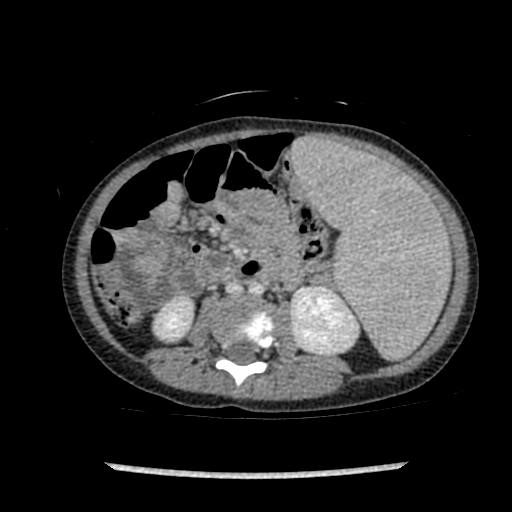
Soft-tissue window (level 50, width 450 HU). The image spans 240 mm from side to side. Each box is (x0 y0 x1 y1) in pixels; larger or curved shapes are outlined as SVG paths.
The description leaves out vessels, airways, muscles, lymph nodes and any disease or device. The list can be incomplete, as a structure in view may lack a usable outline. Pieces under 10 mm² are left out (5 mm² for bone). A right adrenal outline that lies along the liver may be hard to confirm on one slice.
Pediatric CT, axial slice, 2 y, male, IV contrast given.
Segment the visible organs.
Large intestine: outline M145 166L167 179L171 189L166 201L145 221L115 234L121 281L142 314L141 323L128 330L109 316L98 298L89 269L88 244L94 224L110 196L124 180Z; outline M280 130L295 133L287 149L293 174L304 198L328 231L326 264L333 282L332 287L308 280L300 255L301 236L292 217L290 197L283 177V165L280 164L269 174L265 173L253 165L234 143V140L241 136Z. Small intestine at outline M211 142H228L283 193L298 234V258L305 278L290 290L248 278L210 283L198 295H176L145 312L122 277L118 237L147 222L172 195L171 180L150 162L176 150Z. The right kidney is at (151 296 195 344). The left kidney is at outline M303 286H320L333 291L353 313L359 324V335L348 350L326 356L309 353L297 345L290 320V298L295 290Z. The spleen is at outline M300 137L334 141L388 162L426 193L443 220L451 254L445 298L422 342L400 359L391 361L382 356L335 281L333 261L341 230L323 217L296 175L291 149Z. The skeleton is at outline M222 359L228 360L240 366L248 365L254 362H262L266 366L262 372H255L250 374L238 384L235 378L227 370L218 368L216 366V363Z; (245 314 271 338); (259 336 272 346). Outer skin contour: outline M238 116L338 122L375 130L419 157L455 197L475 239L479 264L477 300L461 343L447 363L427 382L395 397L341 409L295 413L200 409L174 403L128 383L108 369L86 345L70 317L62 286L64 249L80 208L106 176L144 148L192 126Z.